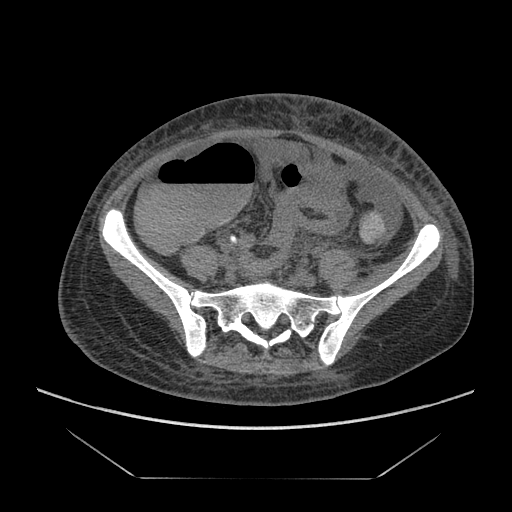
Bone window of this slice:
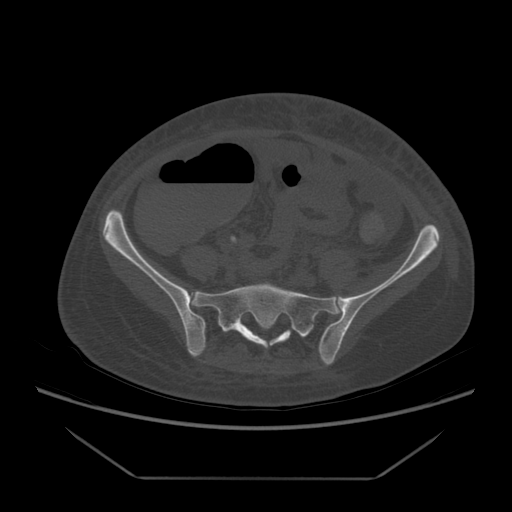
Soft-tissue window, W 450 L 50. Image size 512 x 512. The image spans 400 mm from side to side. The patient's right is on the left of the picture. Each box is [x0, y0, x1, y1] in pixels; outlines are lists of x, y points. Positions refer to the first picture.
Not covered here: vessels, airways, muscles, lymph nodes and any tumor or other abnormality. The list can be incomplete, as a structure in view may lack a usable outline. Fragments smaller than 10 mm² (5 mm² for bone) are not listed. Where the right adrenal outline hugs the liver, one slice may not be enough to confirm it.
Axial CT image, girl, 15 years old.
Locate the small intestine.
Outline 255,138 319,146 342,156 347,163 345,187 352,211 347,226 336,233 325,235 298,228 287,258 272,273 257,277 242,275 238,261 240,234 250,232 257,240 263,240 272,223 274,203 267,191 270,182 258,175 259,158 252,146.
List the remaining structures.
Large intestine: outline 226,139 245,145 255,160 255,184 247,203 232,218 171,254 164,255 150,249 140,239 133,224 134,201 142,181 163,161; outline 369,210 375,210 381,215 386,229 384,238 373,244 367,244 363,242 360,237 358,229 358,223 361,216
Bones: outline 111,210 121,214 125,230 141,256 190,294 196,291 220,294 243,286 270,284 315,298 353,296 389,278 404,262 426,225 432,224 437,229 439,240 415,267 381,289 357,311 330,363 324,362 318,348 324,331 340,315 326,310 315,316 312,328 304,336 292,328 292,320 284,312 270,326 263,327 246,311 240,321 267,342 286,330 290,331 285,340 264,346 234,329 224,331 218,324 218,311 212,305 192,305 190,309 205,323 205,345 199,354 193,355 188,350 184,326 171,298 104,238 104,221
Skin surface: outline 252,94 301,94 353,108 396,134 435,174 465,223 473,257 471,316 460,338 448,349 386,383 330,399 297,405 233,405 177,397 129,381 95,363 70,338 58,306 60,277 76,228 103,176 128,149 170,120 213,102